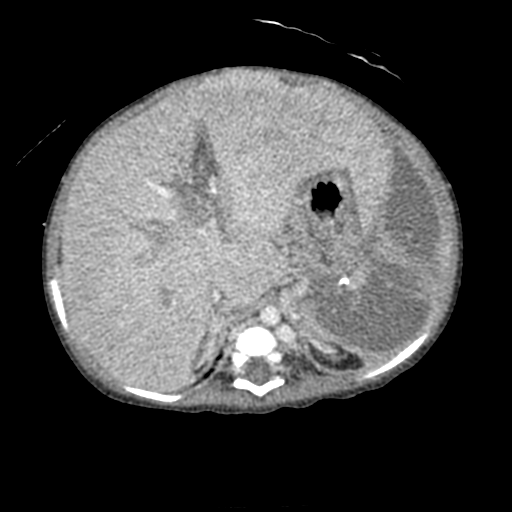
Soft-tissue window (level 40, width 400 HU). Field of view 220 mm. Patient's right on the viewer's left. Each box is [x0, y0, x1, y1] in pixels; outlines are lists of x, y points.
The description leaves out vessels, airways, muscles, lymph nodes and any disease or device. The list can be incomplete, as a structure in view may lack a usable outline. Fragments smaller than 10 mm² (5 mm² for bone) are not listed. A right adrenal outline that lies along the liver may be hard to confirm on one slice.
Axial CT, boy, younger than 2 years, with intravenous contrast.
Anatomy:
Liver: outline 236,70 259,70 295,87 321,86 347,100 389,139 393,151 389,183 377,217 366,236 360,223 352,176 346,167 335,166 304,175 295,185 283,223 272,240 288,263 281,280 259,299 240,307 223,309 226,294 211,279 208,285 209,316 190,364 194,381 171,390 133,387 108,372 86,350 68,319 62,271 62,236 70,190 82,162 105,136 170,96 190,90 216,74; area 114.9 cm². Right adrenal at [194, 332, 217, 369]. Vertebral canal: [245, 359, 270, 385]. The stomach is at outline 335,168 343,168 349,173 362,237 346,251 324,258 309,270 297,269 290,264 274,240 284,225 299,181 308,175; area 11.3 cm². The spleen is at outline 389,134 398,138 410,151 435,193 443,219 445,253 437,298 426,326 401,350 374,360 361,357 314,332 298,310 294,289 301,279 324,261 346,253 372,233 394,167 394,145; area 33.1 cm². Left adrenal at [306, 336, 339, 355]. Bone: [51, 280, 67, 327]; [126, 387, 179, 401]; outline 257,326 267,330 272,335 275,340 275,345 271,351 273,353 278,353 280,357 277,361 273,362 269,360 265,355 250,355 237,370 233,361 233,354 239,351 236,348 236,342 238,337 237,335 248,328 253,328; [233, 377, 283, 395]; outline 424,334 426,336 423,341 407,357 384,371 366,377 370,372 388,363 400,352. The body surface (skin) is at outline 231,66 296,70 324,76 357,90 393,115 423,143 453,190 463,238 461,282 455,305 445,327 428,351 407,370 377,388 350,397 264,413 223,414 143,407 116,400 92,385 72,362 54,329 42,283 43,231 56,188 77,148 103,120 148,92 180,78.